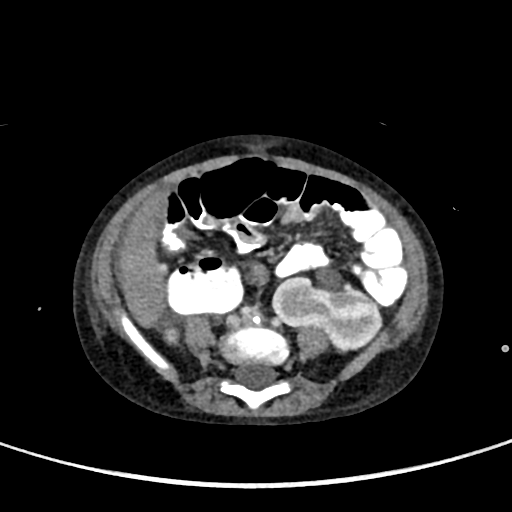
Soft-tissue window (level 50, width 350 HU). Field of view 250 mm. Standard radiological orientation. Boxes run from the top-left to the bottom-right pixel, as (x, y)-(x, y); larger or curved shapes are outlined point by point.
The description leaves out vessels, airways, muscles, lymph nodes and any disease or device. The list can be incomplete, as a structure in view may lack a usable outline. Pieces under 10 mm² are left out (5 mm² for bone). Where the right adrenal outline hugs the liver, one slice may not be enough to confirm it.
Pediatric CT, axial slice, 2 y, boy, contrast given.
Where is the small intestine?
Outline (278, 166) (348, 182) (376, 207) (399, 237) (407, 270) (405, 288) (393, 305) (381, 305) (354, 275) (351, 264) (362, 244) (352, 237) (340, 216) (327, 205) (309, 222) (283, 226) (276, 220) (268, 227) (261, 227) (259, 229) (268, 238) (267, 243) (240, 254) (236, 252) (230, 235) (212, 229) (199, 230) (187, 221) (185, 225) (198, 239) (185, 240) (187, 250) (183, 253) (166, 255) (163, 252) (158, 236) (164, 219) (164, 200) (180, 180) (198, 176) (199, 198) (204, 211) (216, 220) (229, 220) (265, 194); outline (298, 242) (320, 245) (331, 261) (324, 266) (302, 271) (286, 277) (281, 278) (277, 276) (274, 272) (274, 268) (288, 251).
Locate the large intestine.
Outline (211, 255) (220, 256) (238, 267) (244, 289) (243, 300) (226, 313) (197, 315) (176, 313) (167, 301) (168, 275) (185, 262); outline (249, 156) (268, 158) (276, 163) (273, 175) (263, 193) (232, 217) (218, 219) (208, 214) (200, 195) (201, 175) (206, 170); outline (254, 262) (262, 264) (268, 270) (269, 279) (266, 283) (259, 285) (247, 283) (244, 276) (248, 272) (251, 264).
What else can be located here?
Liver: outline (157, 192) (163, 193) (163, 212) (154, 250) (164, 281) (164, 304) (159, 319) (152, 325) (144, 326) (132, 315) (126, 303) (120, 280) (119, 257) (122, 238) (134, 215) (140, 206)
Right kidney: (163, 328)-(179, 345)
Left kidney: outline (295, 277) (309, 279) (311, 285) (318, 290) (356, 291) (367, 296) (375, 304) (380, 318) (376, 334) (356, 349) (339, 352) (333, 347) (328, 332) (321, 325) (288, 324) (274, 310) (273, 296) (280, 284)
Bones: outline (124, 317) (129, 321) (151, 349) (161, 358) (166, 364) (166, 367) (161, 367) (151, 360) (133, 341) (126, 332) (122, 323) (122, 319); outline (223, 382) (226, 382) (230, 385) (240, 385) (254, 392) (259, 392) (274, 385) (286, 383) (289, 390) (285, 393) (275, 395) (263, 401) (256, 407) (251, 407) (240, 397) (222, 391) (221, 388); outline (248, 328) (260, 328) (269, 330) (279, 335) (283, 339) (285, 344) (284, 347) (287, 351) (285, 357) (281, 360) (270, 360) (265, 356) (258, 357) (254, 354) (250, 355) (230, 343) (229, 337) (233, 333)
Skin surface: outline (238, 134) (287, 136) (328, 148) (384, 180) (412, 206) (427, 227) (443, 270) (443, 307) (439, 325) (415, 376) (400, 391) (378, 405) (346, 417) (297, 425) (214, 425) (184, 421) (155, 413) (127, 399) (113, 389) (88, 360) (74, 322) (72, 283) (78, 253) (94, 219) (127, 182) (163, 158) (206, 140)